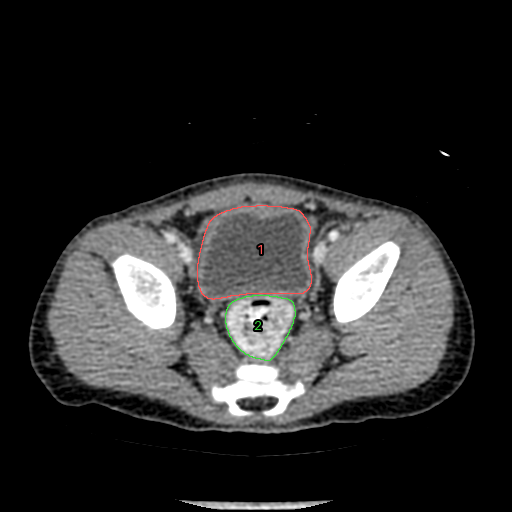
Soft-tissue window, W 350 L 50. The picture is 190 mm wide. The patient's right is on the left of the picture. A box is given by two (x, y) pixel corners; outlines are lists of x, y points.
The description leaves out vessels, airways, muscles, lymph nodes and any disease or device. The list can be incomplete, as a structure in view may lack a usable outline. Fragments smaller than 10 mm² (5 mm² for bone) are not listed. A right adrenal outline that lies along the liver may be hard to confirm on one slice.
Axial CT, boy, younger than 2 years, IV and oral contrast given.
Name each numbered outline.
1: bladder
2: rectum
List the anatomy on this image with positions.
Bladder: outline (256, 205) (293, 208) (306, 218) (310, 226) (307, 248) (311, 274) (309, 288) (303, 293) (247, 293) (207, 298) (198, 286) (197, 263) (209, 221) (226, 210)
Rectum: outline (252, 295) (287, 298) (294, 305) (295, 316) (291, 328) (270, 360) (245, 354) (232, 341) (226, 328) (225, 313) (228, 305) (238, 298)
Bone: outline (126, 254) (151, 264) (170, 281) (176, 305) (173, 321) (167, 327) (150, 327) (128, 309) (113, 265) (119, 257); outline (246, 365) (271, 367) (276, 370) (275, 381) (286, 386) (288, 390) (299, 382) (303, 386) (303, 392) (293, 397) (287, 403) (284, 410) (275, 415) (267, 415) (265, 413) (274, 408) (279, 402) (279, 399) (274, 395) (263, 393) (254, 396) (239, 397) (234, 402) (240, 410) (246, 413) (243, 415) (235, 415) (230, 412) (229, 405) (224, 400) (219, 401) (214, 398) (212, 390) (214, 387) (225, 388) (237, 383) (240, 380) (237, 371) (241, 366); outline (386, 242) (392, 242) (396, 245) (399, 249) (399, 255) (383, 291) (377, 301) (364, 314) (347, 322) (339, 321) (334, 312) (334, 296) (340, 278) (357, 262)
Body surface (skin): outline (246, 172) (302, 178) (393, 202) (412, 210) (429, 225) (459, 273) (474, 323) (474, 349) (469, 369) (449, 397) (428, 411) (406, 418) (333, 425) (285, 434) (240, 434) (187, 431) (103, 408) (71, 405) (47, 390) (30, 359) (30, 324) (42, 288) (74, 235) (92, 220) (109, 212) (193, 182)